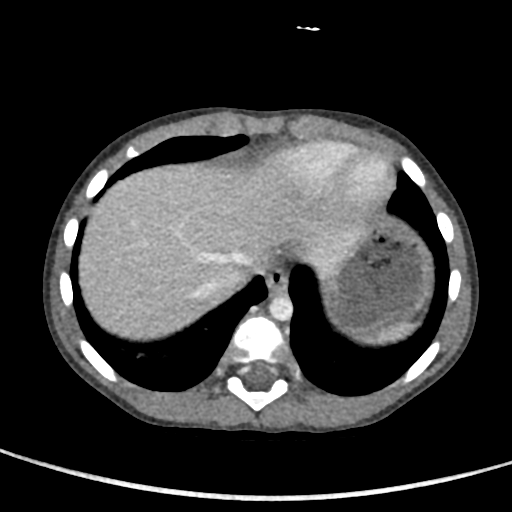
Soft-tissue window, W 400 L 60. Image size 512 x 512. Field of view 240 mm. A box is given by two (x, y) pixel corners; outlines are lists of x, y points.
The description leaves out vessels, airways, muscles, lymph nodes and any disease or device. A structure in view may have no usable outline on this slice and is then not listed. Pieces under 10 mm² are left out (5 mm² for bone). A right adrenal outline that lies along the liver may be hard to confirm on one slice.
Transverse CT slice, 4 y, boy, with contrast.
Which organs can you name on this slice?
Vertebral canal, right lung, left lung, heart, esophagus, liver, spleen and stomach.
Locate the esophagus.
At (267, 266)-(286, 291).
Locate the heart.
Outline (312, 140) (346, 142) (384, 156) (393, 168) (394, 184) (383, 204) (354, 225) (331, 229) (314, 225) (294, 209) (262, 176) (260, 163) (277, 148); area 19.4 cm².
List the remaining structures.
- Vertebral canal: (246, 366)-(270, 388)
- Right lung: outline (74, 260) (77, 270) (75, 281) (89, 317) (121, 351) (136, 359) (159, 360) (175, 355) (187, 335) (210, 313) (225, 308) (258, 277) (263, 281) (266, 295) (241, 316) (215, 366) (205, 377) (184, 389) (150, 389) (120, 374) (86, 337) (74, 304); outline (238, 135) (244, 136) (246, 141) (235, 149) (201, 159) (160, 163) (144, 167) (111, 182) (112, 177) (126, 163) (166, 140) (181, 136) (228, 138); area 19.9 cm²
- Left lung: outline (401, 173) (425, 197) (443, 239) (449, 271) (443, 313) (429, 344) (392, 381) (367, 393) (334, 393) (310, 380) (294, 354) (290, 342) (294, 316) (294, 302) (290, 296) (292, 275) (298, 268) (310, 273) (308, 277) (320, 317) (327, 333) (340, 348) (374, 357) (407, 344) (424, 327) (432, 309) (438, 266) (420, 230) (389, 209); area 21.4 cm²
- Liver: outline (175, 164) (232, 168) (254, 165) (264, 181) (312, 226) (339, 231) (365, 222) (367, 227) (323, 279) (302, 257) (296, 244) (285, 239) (271, 248) (269, 257) (242, 286) (189, 323) (150, 339) (118, 335) (93, 316) (85, 301) (79, 275) (84, 234) (94, 209) (116, 184) (140, 172); area 65.3 cm²
- Spleen: outline (403, 323) (414, 323) (416, 324) (416, 326) (413, 331) (409, 334) (396, 341) (385, 344) (373, 344) (355, 337) (376, 336); area 1.4 cm²
- Stomach: outline (380, 219) (404, 226) (420, 241) (428, 263) (427, 289) (419, 306) (403, 321) (374, 335) (350, 334) (340, 329) (330, 317) (326, 297) (328, 280) (343, 258); area 19.2 cm²
- Bone: (60, 273)-(72, 305); (64, 219)-(77, 246); outline (82, 341) (89, 344) (111, 368) (115, 377) (114, 380) (110, 380) (102, 375) (88, 360) (81, 348); (86, 170)-(107, 197); (127, 147)-(137, 157); outline (232, 377) (238, 378) (243, 388) (248, 392) (268, 392) (272, 388) (274, 383) (278, 380) (283, 380) (287, 385) (286, 390) (281, 395) (267, 403) (260, 409) (255, 410) (228, 388) (228, 380); outline (254, 317) (263, 317) (269, 320) (274, 324) (281, 335) (282, 342) (270, 354) (270, 357) (274, 361) (269, 361) (263, 358) (248, 361) (241, 361) (238, 359) (246, 358) (249, 354) (245, 349) (240, 348) (235, 344) (234, 336) (243, 323); (402, 158)-(424, 185); outline (436, 342) (438, 343) (439, 347) (433, 359) (417, 376) (409, 381) (405, 381) (407, 373) (410, 368) (426, 350); (437, 212)-(453, 241); (449, 270)-(460, 300)
- Body surface (skin): outline (207, 107) (254, 110) (318, 108) (372, 118) (406, 137) (428, 160) (457, 202) (469, 230) (477, 266) (478, 302) (471, 335) (458, 359) (440, 378) (382, 419) (362, 427) (326, 433) (256, 433) (159, 426) (134, 417) (97, 391) (72, 369) (58, 350) (45, 316) (42, 284) (52, 228) (70, 189) (89, 163) (129, 130) (167, 114)